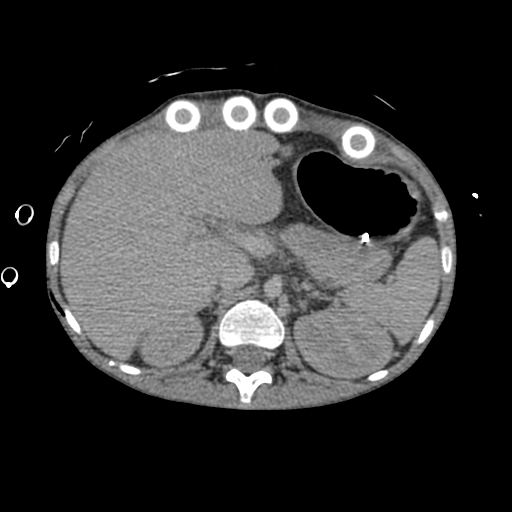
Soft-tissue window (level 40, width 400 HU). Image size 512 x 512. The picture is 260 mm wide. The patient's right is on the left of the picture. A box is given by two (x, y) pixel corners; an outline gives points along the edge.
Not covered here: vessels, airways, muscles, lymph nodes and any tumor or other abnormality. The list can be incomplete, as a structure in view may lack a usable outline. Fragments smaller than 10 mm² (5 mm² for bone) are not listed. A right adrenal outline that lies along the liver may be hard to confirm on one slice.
CT, axial slice, 6 y, boy, IV contrast given.
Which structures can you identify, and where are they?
- Spinal canal: outline (243, 345) (257, 346) (263, 354) (262, 364) (259, 368) (254, 371) (243, 371) (238, 369) (233, 363) (233, 351) (237, 347)
- Liver: outline (214, 128) (253, 130) (269, 134) (277, 141) (279, 145) (271, 154) (275, 160) (271, 172) (281, 189) (281, 207) (273, 218) (264, 223) (243, 223) (207, 215) (203, 219) (205, 227) (246, 254) (247, 263) (253, 269) (250, 278) (236, 288) (226, 288) (217, 283) (213, 296) (198, 312) (160, 321) (138, 338) (125, 360) (119, 359) (88, 335) (64, 289) (61, 255) (73, 203) (94, 168) (125, 140) (152, 131) (190, 134)
- Spleen: outline (425, 237) (432, 238) (437, 246) (439, 284) (424, 320) (410, 339) (401, 344) (385, 323) (367, 311) (344, 302) (340, 292) (360, 285) (385, 285) (395, 273) (404, 252)
- Stomach: outline (316, 148) (327, 149) (355, 164) (394, 168) (413, 181) (419, 189) (421, 203) (410, 231) (390, 242) (361, 243) (320, 223) (308, 210) (292, 181) (295, 161)
- Pancreas: outline (292, 225) (315, 228) (364, 248) (387, 248) (391, 259) (384, 272) (374, 279) (351, 286) (328, 285) (316, 278) (283, 240) (279, 230)
- Right kidney: outline (182, 317) (198, 318) (203, 326) (202, 338) (195, 351) (183, 361) (167, 366) (154, 366) (146, 362) (140, 352) (142, 341) (146, 335) (161, 324)
- Left kidney: outline (329, 309) (355, 310) (377, 322) (393, 343) (393, 352) (387, 362) (371, 373) (350, 378) (335, 377) (316, 370) (298, 348) (294, 324) (301, 316)
- Bones: (50, 242)-(58, 263); (66, 310)-(79, 332); (120, 365)-(139, 373); outline (247, 301) (257, 301) (264, 304) (277, 317) (283, 327) (283, 337) (280, 343) (274, 347) (266, 347) (254, 343) (227, 345) (222, 342) (220, 338) (220, 325) (225, 315) (236, 305); outline (232, 369) (236, 369) (246, 377) (258, 371) (265, 371) (270, 375) (271, 381) (259, 384) (249, 397) (249, 401) (246, 402) (242, 400) (242, 396) (236, 384) (232, 381) (229, 381) (225, 376) (225, 374); (369, 370)-(386, 380); (418, 320)-(433, 342); (435, 211)-(447, 219); (442, 248)-(451, 272)
- Skin surface: outline (219, 89) (288, 94) (368, 120) (411, 149) (439, 184) (449, 205) (455, 230) (456, 266) (451, 300) (443, 320) (420, 356) (388, 383) (345, 401) (300, 409) (228, 409) (182, 403) (142, 393) (107, 375) (80, 353) (66, 333) (48, 292) (45, 259) (50, 211) (65, 180) (94, 147) (166, 100) (179, 94)